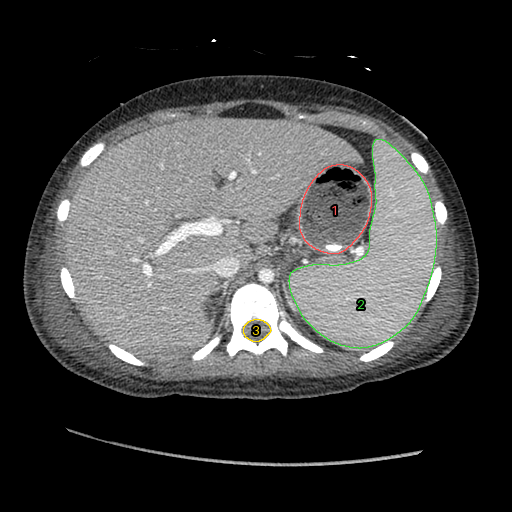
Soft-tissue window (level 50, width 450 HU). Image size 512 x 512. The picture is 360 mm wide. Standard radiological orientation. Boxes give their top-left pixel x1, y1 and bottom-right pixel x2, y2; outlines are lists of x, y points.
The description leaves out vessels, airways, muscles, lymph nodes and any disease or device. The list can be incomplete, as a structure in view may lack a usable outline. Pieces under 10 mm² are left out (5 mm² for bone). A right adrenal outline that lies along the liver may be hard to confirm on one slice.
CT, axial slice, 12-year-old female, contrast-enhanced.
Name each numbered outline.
1: stomach
2: spleen
3: spinal canal
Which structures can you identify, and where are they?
| Label | Position |
|---|---|
| Liver | outline [196, 118, 284, 119, 311, 124, 347, 142, 359, 153, 361, 160, 359, 163, 328, 162, 307, 180, 260, 250, 235, 276, 226, 277, 215, 288, 208, 317, 208, 334, 199, 348, 177, 357, 147, 359, 108, 340, 88, 320, 68, 262, 70, 215, 86, 176, 111, 148, 151, 126] |
| Right adrenal gland | outline [228, 280, 229, 283, 226, 288, 223, 300, 221, 302, 224, 293, 224, 288, 221, 288, 217, 292, 216, 290, 222, 283] |
| Spinal canal | x1=243 y1=319 x2=271 y2=341 |
| Left adrenal gland | outline [282, 281, 284, 283, 285, 291, 294, 304, 296, 311, 294, 311, 291, 308, 284, 294, 282, 288] |
| Spleen | outline [375, 139, 385, 140, 394, 147, 423, 181, 435, 221, 436, 248, 429, 283, 410, 322, 389, 339, 358, 348, 340, 345, 317, 332, 301, 315, 288, 280, 290, 272, 297, 268, 312, 264, 345, 264, 360, 259, 367, 252, 376, 202, 372, 159] |
| Pancreas | x1=289 y1=236 x2=301 y2=245 |
| Stomach | outline [336, 164, 350, 166, 365, 178, 371, 191, 371, 207, 365, 227, 352, 244, 339, 253, 327, 253, 315, 249, 304, 240, 299, 229, 299, 216, 302, 199, 312, 180, 324, 168] |
| Skeleton | x1=57 y1=200 x2=70 y2=220; x1=60 y1=268 x2=74 y2=297; outline [97, 144, 102, 144, 103, 149, 89, 164, 82, 165, 81, 159, 84, 154, 90, 148]; outline [111, 344, 133, 355, 142, 363, 140, 365, 136, 365, 119, 358, 110, 349, 109, 346]; outline [216, 337, 218, 339, 218, 342, 210, 352, 204, 358, 199, 360, 194, 359, 194, 354]; outline [252, 283, 266, 288, 274, 296, 277, 310, 281, 314, 277, 319, 278, 325, 282, 320, 285, 320, 300, 335, 322, 350, 317, 353, 312, 352, 280, 330, 287, 343, 285, 355, 278, 349, 271, 347, 257, 354, 241, 349, 231, 356, 227, 350, 233, 333, 233, 324, 229, 316, 231, 302, 238, 289] with a hole [254, 320, 260, 320, 270, 328, 267, 337, 254, 343, 244, 340, 239, 334, 241, 327, 246, 322]; outline [387, 341, 390, 341, 393, 344, 390, 349, 384, 354, 369, 361, 363, 361, 360, 359, 364, 354, 368, 353, 374, 348]; x1=411 y1=153 x2=428 y2=172; outline [437, 267, 441, 271, 439, 283, 433, 295, 427, 301, 425, 301, 433, 271]; x1=435 y1=202 x2=446 y2=223 |
| Outer skin contour | outline [248, 74, 296, 76, 352, 88, 382, 102, 426, 136, 455, 181, 473, 235, 479, 289, 469, 327, 446, 355, 429, 365, 348, 391, 297, 399, 221, 399, 193, 395, 137, 397, 114, 391, 70, 371, 51, 355, 39, 339, 24, 299, 24, 260, 28, 237, 38, 203, 56, 167, 95, 123, 144, 92, 192, 78] |